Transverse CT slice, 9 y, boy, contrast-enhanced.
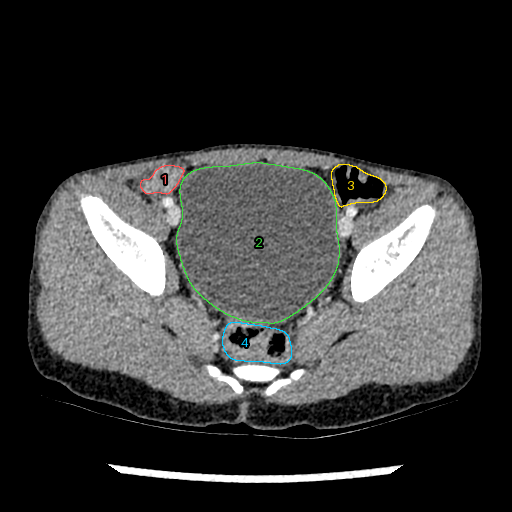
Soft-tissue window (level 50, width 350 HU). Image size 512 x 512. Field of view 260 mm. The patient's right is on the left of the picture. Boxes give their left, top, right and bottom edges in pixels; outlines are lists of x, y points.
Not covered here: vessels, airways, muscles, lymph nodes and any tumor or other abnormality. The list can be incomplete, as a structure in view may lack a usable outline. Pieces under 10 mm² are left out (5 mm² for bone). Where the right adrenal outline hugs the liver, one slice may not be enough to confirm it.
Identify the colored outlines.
1: small intestine
2: urinary bladder
3: large intestine
4: rectum
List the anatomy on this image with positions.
Small intestine: left=140, top=165, right=184, bottom=194; 2.3 cm²
Large intestine: left=331, top=164, right=386, bottom=207; 4.5 cm²
Urinary bladder: outline (252, 162) (299, 168) (316, 174) (330, 189) (336, 206) (339, 257) (331, 280) (304, 307) (274, 323) (238, 319) (204, 299) (189, 282) (176, 244) (182, 218) (179, 189) (183, 178) (199, 168); 55.9 cm²
Rectum: left=222, top=322, right=291, bottom=364; 6.2 cm²
Bones: outline (86, 196) (99, 198) (123, 222) (156, 241) (164, 256) (165, 264) (165, 285) (160, 294) (153, 295) (143, 290) (108, 257) (94, 237) (82, 208) (81, 200); outline (208, 366) (217, 368) (222, 376) (228, 376) (236, 380) (242, 387) (242, 390) (238, 393) (227, 382) (212, 376) (209, 373); left=234, top=365, right=278, bottom=380; left=266, top=379, right=290, bottom=395; left=291, top=370, right=303, bottom=379; outline (423, 205) (430, 206) (434, 216) (420, 250) (410, 263) (375, 295) (362, 302) (356, 301) (351, 293) (351, 271) (357, 255) (364, 247) (393, 230)
Skin surface: outline (233, 143) (315, 148) (361, 162) (416, 170) (445, 180) (460, 194) (473, 216) (477, 231) (482, 313) (477, 365) (459, 391) (439, 401) (356, 426) (267, 431) (233, 425) (191, 427) (142, 419) (79, 397) (38, 370) (27, 341) (28, 287) (36, 225) (54, 190) (68, 177) (90, 168)